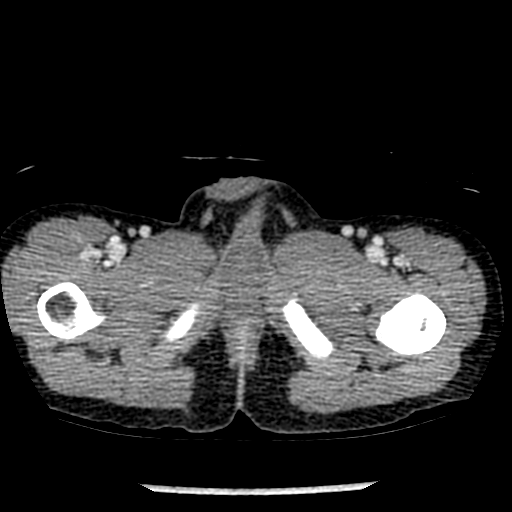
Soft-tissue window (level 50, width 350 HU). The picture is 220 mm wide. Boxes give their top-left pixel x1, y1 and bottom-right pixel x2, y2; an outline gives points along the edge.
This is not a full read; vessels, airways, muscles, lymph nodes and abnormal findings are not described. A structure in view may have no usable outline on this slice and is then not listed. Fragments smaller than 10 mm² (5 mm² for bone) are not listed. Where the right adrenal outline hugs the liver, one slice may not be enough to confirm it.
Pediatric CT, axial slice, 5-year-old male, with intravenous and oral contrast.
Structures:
[{"structure": "right proximal femur", "location": ["outline [65, 281, 75, 283, 82, 288, 91, 307, 100, 317, 95, 326, 83, 334, 67, 340, 51, 335, 44, 328, 37, 314, 37, 301, 40, 295, 49, 287]"]},
{"structure": "left proximal femur", "location": ["outline [420, 292, 428, 296, 443, 310, 447, 320, 446, 328, 441, 339, 430, 350, 419, 355, 402, 355, 379, 342, 375, 337, 376, 329, 383, 313, 401, 299]"]},
{"structure": "other bones", "location": ["x1=167 y1=305 x2=196 y2=340", "outline [290, 300, 294, 300, 303, 309, 311, 322, 331, 343, 332, 349, 326, 356, 318, 357, 312, 354, 297, 338, 296, 334, 290, 327, 283, 311, 283, 308]"]},
{"structure": "skin surface", "location": ["outline [233, 175, 259, 175, 279, 180, 294, 188, 318, 210, 333, 217, 378, 214, 424, 216, 453, 223, 477, 238, 497, 270, 502, 317, 490, 356, 473, 388, 453, 403, 389, 425, 327, 434, 279, 434, 246, 421, 236, 421, 206, 433, 140, 430, 81, 419, 53, 407, 32, 379, 1, 305, 4, 300, 0, 272, 1, 229, 31, 210, 57, 203, 96, 204, 152, 217, 168, 217, 199, 188]"]}]